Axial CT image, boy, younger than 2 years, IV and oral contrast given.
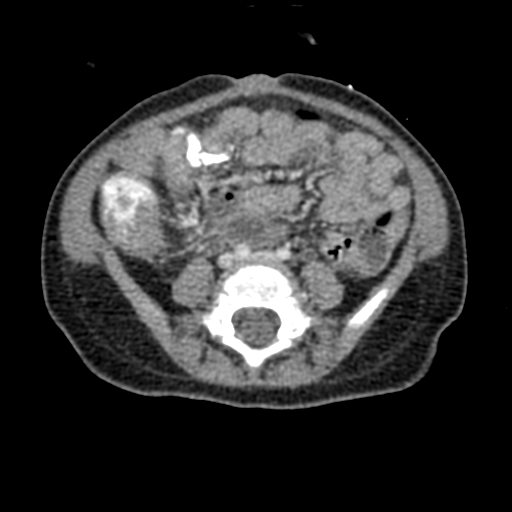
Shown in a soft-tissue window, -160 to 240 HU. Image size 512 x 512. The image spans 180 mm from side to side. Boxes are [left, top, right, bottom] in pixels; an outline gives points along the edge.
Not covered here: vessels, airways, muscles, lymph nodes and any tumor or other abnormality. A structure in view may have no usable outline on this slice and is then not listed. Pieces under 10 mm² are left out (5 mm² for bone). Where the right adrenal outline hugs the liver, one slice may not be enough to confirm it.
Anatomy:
[{"structure": "small bowel", "location": ["outline 153,127 165,127 169,136 184,139 183,157 197,175 197,180 192,191 181,198 172,198 163,180 110,162 116,150 129,136", "outline 233,104 246,105 256,112 277,107 292,113 298,122 326,122 344,132 354,129 368,132 380,138 385,143 385,150 402,161 404,169 399,183 411,189 411,220 390,252 388,262 377,275 359,277 341,270 346,257 360,248 357,234 365,221 334,224 322,221 318,216 317,208 323,194 319,182 324,175 334,171 339,162 338,153 333,148 322,145 293,158 286,166 247,166 242,162 238,144 233,138 221,151 208,149 202,144 202,128", "outline 230,181 248,181 254,186 282,183 300,183 303,186 306,205 298,211 281,215 281,220 293,227 286,242 269,249 255,249 243,243 223,243 216,238 203,193 209,186"]},
{"structure": "large bowel", "location": ["outline 119,169 130,170 146,177 155,191 161,213 163,245 160,256 154,261 134,257 116,248 108,240 102,227 98,205 100,183 104,176", "outline 180,123 192,127 198,134 201,146 209,152 221,153 226,149 229,142 232,142 235,145 235,149 231,158 227,162 221,164 209,165 200,168 191,167 186,158 186,139 181,135 171,135 168,133 172,128", "[294, 106, 324, 120]", "outline 325,229 332,230 340,234 351,235 355,238 357,242 357,248 343,258 339,268 335,268 327,261 320,247 319,238 322,231"]},
{"structure": "bone", "location": ["outline 258,265 277,270 287,280 291,289 290,296 296,301 295,305 310,319 301,334 290,339 289,346 252,366 240,352 225,344 220,335 213,334 204,319 219,304 219,295 227,294 224,289 225,282 241,268 with a hole 243,306 264,306 277,312 281,325 275,343 262,350 252,350 234,337 231,315", "outline 384,289 386,290 385,296 368,317 362,323 350,324 350,320 374,296"]},
{"structure": "body surface (skin)", "location": ["outline 277,73 307,74 334,80 372,98 423,145 451,184 465,232 467,285 461,309 445,333 430,367 419,380 398,391 300,409 245,408 193,399 147,396 106,382 83,363 59,330 42,292 42,230 60,177 78,152 107,125 140,100 160,90 207,74"]}]